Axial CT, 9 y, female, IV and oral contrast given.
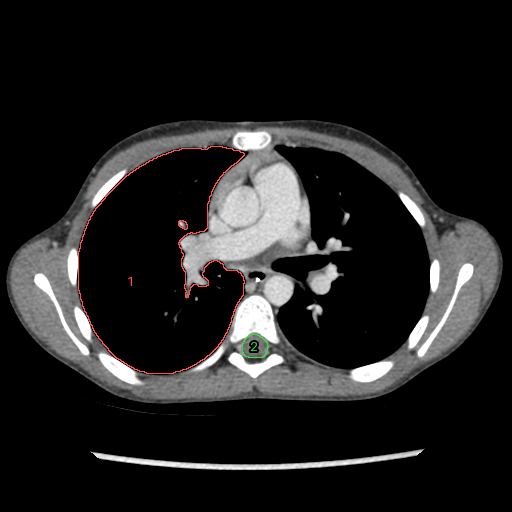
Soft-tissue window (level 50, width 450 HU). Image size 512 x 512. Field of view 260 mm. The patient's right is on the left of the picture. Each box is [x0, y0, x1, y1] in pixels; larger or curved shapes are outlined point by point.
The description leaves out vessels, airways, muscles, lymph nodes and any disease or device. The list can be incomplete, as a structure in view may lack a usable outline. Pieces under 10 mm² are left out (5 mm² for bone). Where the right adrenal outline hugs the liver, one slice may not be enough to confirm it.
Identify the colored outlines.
1: right lung
2: vertebral canal
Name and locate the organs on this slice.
- Vertebral canal: [242, 334, 268, 357]
- Right lung: outline 210,146 232,148 244,155 215,184 207,204 207,228 188,233 178,243 183,253 181,265 185,271 185,296 193,284 208,284 202,272 213,260 222,263 227,270 241,273 243,295 223,339 204,359 173,373 139,371 108,350 84,311 78,290 80,242 95,208 130,172 173,150 206,149
- Left lung: outline 280,145 314,147 347,156 383,181 421,229 429,257 427,299 405,341 378,361 352,368 325,365 297,350 278,324 278,311 292,296 296,280 277,271 272,264 281,258 327,255 342,248 341,241 335,237 322,246 313,239 308,197 297,172 279,153 277,147 with a hole 329,263 336,266 338,276 329,291 318,296 305,279 310,270
- Heart: outline 274,160 285,160 291,166 305,194 309,210 307,240 296,251 288,251 275,241 256,255 225,262 212,243 210,206 245,171
- Thymus: outline 270,149 276,151 281,157 269,158 254,162 235,174 227,181 219,191 214,190 222,176 249,154
- Esophagus: [246, 268, 267, 284]
- Bone: outline 38,273 41,273 46,277 67,326 76,338 87,348 87,354 81,352 65,330 51,298 35,283 34,277; [67, 249, 77, 284]; [74, 307, 90, 339]; outline 121,171 124,171 123,175 94,205 92,203 93,199 100,188; outline 101,353 114,358 131,369 134,372 134,376 139,383 129,383 114,375 100,360 99,355; outline 220,347 222,348 222,351 214,362 201,369 196,369 198,366 211,357; outline 233,353 239,354 247,364 262,363 272,354 280,356 282,360 279,363 265,369 257,376 252,377 247,372 240,369 229,360 230,356; [230, 296, 277, 342]; [233, 132, 269, 149]; [352, 362, 392, 382]; [400, 193, 424, 225]; [409, 316, 428, 347]; outline 466,263 471,264 473,267 471,276 460,287 457,292 453,305 445,321 428,346 425,353 422,356 419,356 418,350 440,322 448,308 456,288 459,271 461,267; [430, 260, 439, 291]
- Body surface (skin): outline 182,120 319,120 354,128 385,145 406,163 440,206 477,222 495,240 501,255 501,276 495,295 477,326 450,354 400,387 379,397 360,401 244,399 184,404 141,403 106,391 59,361 34,340 12,307 6,289 6,273 11,259 25,242 66,211 91,169 111,147 140,130